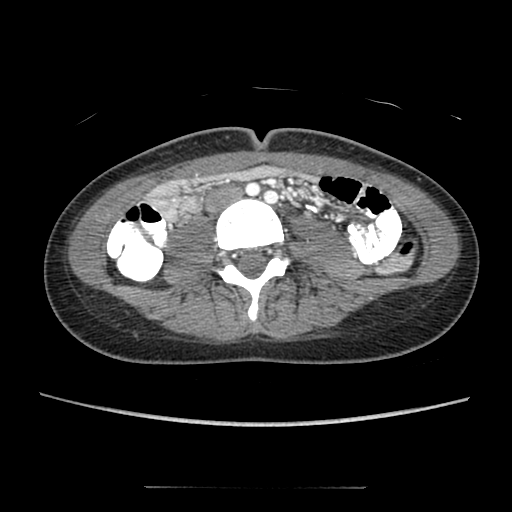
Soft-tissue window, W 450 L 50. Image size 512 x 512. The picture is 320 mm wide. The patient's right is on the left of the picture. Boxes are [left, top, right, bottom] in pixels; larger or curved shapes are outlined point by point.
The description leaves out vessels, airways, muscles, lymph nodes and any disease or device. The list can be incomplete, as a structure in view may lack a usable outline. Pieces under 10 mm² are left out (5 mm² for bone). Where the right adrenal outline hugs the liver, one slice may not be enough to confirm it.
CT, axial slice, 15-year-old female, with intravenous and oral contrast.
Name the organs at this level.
Small intestine and large intestine.
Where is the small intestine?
Outline 261,165 276,165 317,175 346,176 377,187 391,200 401,221 397,242 379,260 363,263 345,229 350,222 364,225 369,218 322,192 312,182 296,176 267,176 242,181 223,179 206,183 198,188 202,198 199,209 176,222 171,221 146,195 166,180; [303, 202, 319, 213]; about 27.6 cm² on this slice.
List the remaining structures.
- Large intestine: outline 139,200 151,203 167,224 163,263 158,273 146,282 123,275 107,254 106,247 110,233 121,214; outline 408,236 413,236 419,240 417,257 412,266 406,272 396,272 386,275 376,273 376,270 381,262 392,254 398,245; about 18.5 cm² on this slice
- Skeleton: outline 240,200 258,201 269,206 279,219 283,231 283,239 255,247 221,248 216,241 218,219 226,208; outline 273,258 286,260 287,265 282,275 272,276 262,286 257,301 256,317 254,319 251,319 248,315 248,309 252,300 251,294 245,288 235,283 229,283 225,281 221,276 220,271 230,264 247,278 255,279 263,273 266,266
- Outer skin contour: outline 225,126 246,128 257,133 281,128 328,132 388,154 436,182 464,211 478,245 475,287 458,319 441,336 419,349 398,357 361,363 231,361 151,365 108,357 77,339 54,313 44,283 46,247 61,213 91,181 120,162 174,138